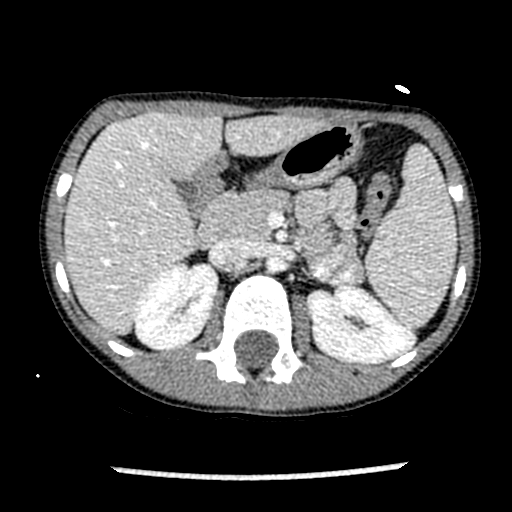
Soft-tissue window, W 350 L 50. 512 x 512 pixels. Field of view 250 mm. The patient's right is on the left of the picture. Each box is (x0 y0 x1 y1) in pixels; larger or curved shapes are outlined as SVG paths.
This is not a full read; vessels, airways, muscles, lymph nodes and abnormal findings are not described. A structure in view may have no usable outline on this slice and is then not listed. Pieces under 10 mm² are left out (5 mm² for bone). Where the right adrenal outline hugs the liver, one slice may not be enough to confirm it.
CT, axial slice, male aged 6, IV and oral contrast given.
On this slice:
Vertebral canal: (233 332 273 367). The liver is at outline M145 115L215 117L226 121L305 118L323 119L326 125L294 137L263 155H241L226 147L191 179H173L191 222L190 250L154 278L137 299L132 327L118 331L96 320L76 292L67 260L65 223L76 177L98 137L116 122Z. Gallbladder: (179 182 195 202). Spleen at outline M413 144L421 145L434 158L453 209L456 230L455 258L447 287L428 319L413 328L378 296L367 271L370 246L382 220L398 202L404 159Z. Stomach at outline M338 120L349 121L360 129L363 146L359 156L321 183L299 189L287 187L281 181L276 166L280 155L292 144L322 131Z. Pancreas at outline M258 189H275L283 193L282 202L266 214L263 231L260 234L221 238L209 245H202L201 231L211 209L226 196Z. Large bowel: (357 164 394 240). Right kidney: outline M183 263L197 268L206 267L217 276L207 319L200 333L191 341L164 349H150L139 340L133 327L138 303L161 274L172 265L179 266Z. The left kidney is at outline M341 288H355L374 298L415 334L413 344L398 355L375 363H353L321 351L312 335L309 299L316 293L331 296Z. The bone is at (56 174 72 196); (56 262 68 291); (108 341 132 356); outline M253 276L272 278L286 294L291 321V348L300 363L289 382L277 383L272 379L276 373L271 363L278 352L279 344L276 336L264 329L240 332L233 343L235 367L244 379L242 382L220 379L216 365L210 359L196 358L199 352H210L220 344L230 297L239 284Z; (395 354 412 365); (449 185 462 201); (454 267 465 295). Body surface (skin) at outline M171 90L245 96L337 97L398 103L424 110L444 126L459 149L473 183L479 214L481 258L477 288L469 311L451 342L430 365L392 395L365 407L306 417H267L204 413L161 403L122 382L83 349L56 310L42 271L39 217L48 174L70 130L95 104L121 93Z.